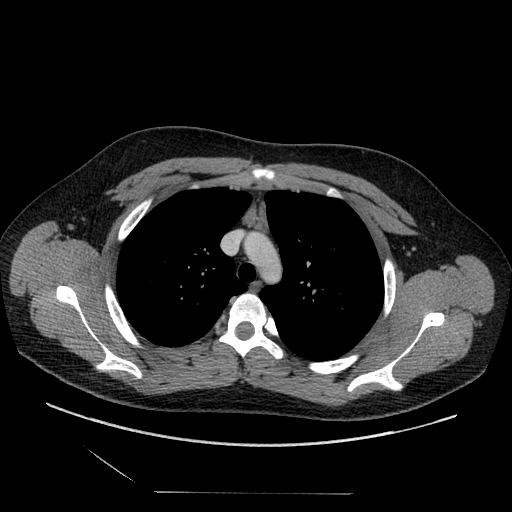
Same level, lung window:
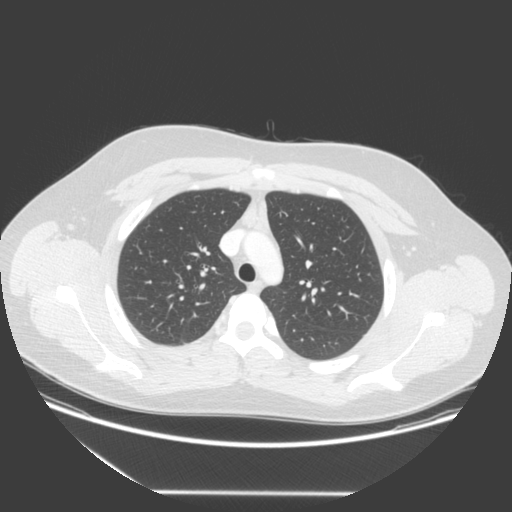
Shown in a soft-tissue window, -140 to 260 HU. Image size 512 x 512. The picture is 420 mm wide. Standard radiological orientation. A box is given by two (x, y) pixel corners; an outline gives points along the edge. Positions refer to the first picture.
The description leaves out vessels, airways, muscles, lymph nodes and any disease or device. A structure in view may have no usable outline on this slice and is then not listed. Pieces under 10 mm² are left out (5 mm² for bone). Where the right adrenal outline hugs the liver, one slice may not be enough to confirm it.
Axial CT image, male aged 15, with intravenous and oral contrast.
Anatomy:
| Label | Position |
|---|---|
| Right lung | outline (208, 188) (226, 188) (250, 196) (242, 215) (221, 236) (219, 249) (231, 260) (238, 279) (238, 271) (243, 264) (250, 264) (255, 276) (252, 281) (244, 282) (244, 291) (229, 298) (219, 316) (200, 337) (182, 345) (155, 343) (130, 322) (120, 303) (116, 286) (120, 252) (130, 233) (159, 204) (187, 190) with a hole (205, 267) (208, 270) (202, 276) (199, 273) |
| Spinal canal | (234, 321)-(255, 338) |
| Thymus | outline (256, 196) (259, 196) (263, 200) (266, 231) (255, 226) (241, 224) (246, 218) (251, 204) |
| Esophagus | (249, 280)-(262, 292) |
| Left lung | outline (273, 190) (314, 194) (344, 202) (363, 223) (373, 243) (383, 278) (381, 308) (362, 337) (336, 357) (308, 359) (293, 351) (280, 336) (272, 312) (260, 298) (260, 293) (266, 287) (278, 284) (284, 274) (280, 248) (270, 230) (266, 212) (265, 196) with a hole (307, 259) (312, 263) (308, 268) (305, 266) |
| Skeleton | outline (58, 286) (67, 286) (73, 290) (76, 295) (81, 313) (93, 334) (115, 356) (134, 364) (141, 374) (140, 377) (124, 369) (100, 369) (97, 367) (105, 359) (106, 354) (104, 349) (90, 333) (83, 322) (80, 313) (76, 308) (69, 303) (60, 301) (56, 297) (56, 290); outline (107, 287) (111, 290) (127, 325) (137, 342) (136, 344) (133, 344) (128, 341) (122, 335) (114, 323) (106, 302); outline (146, 200) (150, 200) (149, 206) (146, 211) (130, 231) (123, 238) (120, 239) (119, 232) (123, 222) (139, 204); outline (245, 294) (255, 296) (263, 307) (265, 318) (272, 319) (277, 333) (274, 334) (270, 332) (265, 324) (261, 327) (261, 331) (281, 350) (281, 357) (277, 358) (260, 345) (254, 346) (242, 355) (233, 346) (219, 340) (228, 330) (230, 310) (233, 304) (239, 297) with a hole (243, 320) (250, 321) (255, 330) (254, 334) (247, 340) (240, 340) (234, 334) (235, 327); (254, 170)-(273, 178); outline (351, 356) (355, 356) (355, 360) (339, 371) (331, 373) (320, 373) (313, 370) (310, 367) (313, 363) (333, 361) (348, 358); (328, 189)-(334, 193); outline (394, 360) (396, 361) (392, 366) (391, 374) (392, 377) (401, 385) (400, 388) (393, 389) (380, 382) (370, 381) (361, 383) (350, 391) (348, 390) (348, 387) (352, 381) (358, 376) (379, 370); (384, 261)-(395, 313); outline (430, 312) (438, 312) (443, 314) (444, 321) (441, 325) (428, 326) (425, 328) (411, 348) (400, 357) (414, 342) (422, 326) (424, 317) |
| Outer skin contour | outline (160, 126) (208, 128) (253, 140) (285, 144) (361, 146) (390, 154) (420, 171) (495, 241) (511, 265) (510, 290) (503, 318) (483, 371) (458, 391) (416, 411) (388, 419) (350, 423) (241, 412) (162, 413) (132, 409) (98, 399) (38, 368) (19, 350) (8, 318) (1, 289) (1, 234) (36, 197) (102, 149) (133, 132) |